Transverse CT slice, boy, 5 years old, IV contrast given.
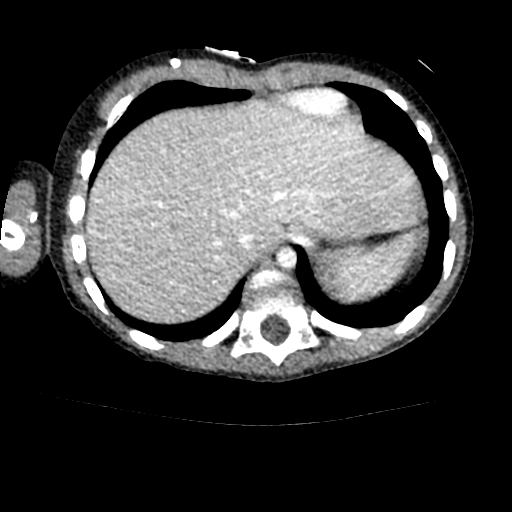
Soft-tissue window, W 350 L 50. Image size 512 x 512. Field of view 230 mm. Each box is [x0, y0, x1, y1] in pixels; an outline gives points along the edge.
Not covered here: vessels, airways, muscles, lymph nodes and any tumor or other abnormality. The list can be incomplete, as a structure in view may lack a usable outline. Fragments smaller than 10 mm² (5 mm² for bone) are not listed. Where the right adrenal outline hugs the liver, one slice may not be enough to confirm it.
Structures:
The liver is at outline 251,101 264,102 320,126 369,136 393,150 406,162 419,184 425,207 423,221 381,233 375,232 375,221 366,213 319,228 286,221 281,226 284,233 280,241 257,254 225,296 202,315 178,322 156,322 132,315 103,287 90,258 88,204 102,167 129,133 160,114; 93.6 cm². The right lung is at outline 172,81 190,82 206,88 244,90 248,95 243,99 212,103 187,103 156,111 128,129 97,166 98,154 106,136 129,106 154,86 162,82; outline 239,285 239,300 231,314 216,329 199,337 181,340 163,339 127,323 116,312 117,309 127,316 147,324 160,326 178,326 181,324 188,324 204,318 220,308; 9.6 cm². The spinal canal is at [261, 316, 289, 343]. Heart at outline 306,87 330,88 348,97 359,110 361,117 359,127 355,130 331,127 285,111 268,101 268,97 275,92; 5.4 cm². Esophagus at [286, 223, 310, 238]. Left lung: outline 336,83 370,88 386,96 410,120 423,139 441,183 447,238 443,245 439,277 424,299 400,319 385,325 349,325 323,315 306,298 298,278 300,248 313,281 330,302 358,311 377,309 395,302 416,283 430,250 430,207 420,176 401,151 366,128 362,108 353,97 336,87; 15.6 cm². The stomach is at [316, 215, 374, 254]; 3.4 cm². Spleen at outline 416,227 421,227 422,237 415,257 405,273 380,294 364,301 345,303 329,295 320,284 317,276 317,259 320,253 355,256; 9.3 cm². The bones are at [0, 219, 24, 250]; [69, 195, 84, 223]; [71, 235, 86, 262]; [80, 150, 94, 179]; [84, 277, 107, 313]; [108, 95, 131, 126]; [130, 330, 163, 349]; [202, 313, 238, 346]; outline 269,299 285,299 287,303 291,301 295,307 300,306 306,314 307,324 317,343 288,353 279,364 276,364 260,351 233,356 232,350 240,336 240,326 244,314 247,311 259,309 260,305 266,304 with a hole 274,311 280,313 288,321 291,328 286,340 278,346 266,341 259,332 261,320 267,313; [253, 270, 280, 287]; outline 314,311 327,320 336,324 352,328 358,331 360,334 355,339 346,338 337,336 327,329 320,327 318,325 314,325 311,321 311,314; [385, 90, 407, 109]; [395, 306, 426, 333]; [417, 120, 431, 142]; [433, 155, 448, 180]; [444, 190, 456, 220]; [444, 240, 455, 278]. Skin surface at outline 178,48 214,48 241,60 308,52 356,56 392,71 418,94 439,123 459,160 469,190 473,220 471,250 461,283 450,303 431,325 408,343 374,359 287,381 251,381 187,371 130,352 78,311 50,272 42,271 18,284 1,284 0,225 4,212 1,206 16,172 24,164 44,161 54,153 77,107 106,77 136,58.